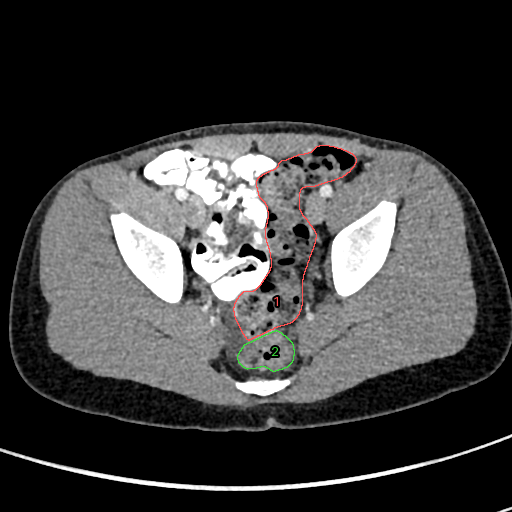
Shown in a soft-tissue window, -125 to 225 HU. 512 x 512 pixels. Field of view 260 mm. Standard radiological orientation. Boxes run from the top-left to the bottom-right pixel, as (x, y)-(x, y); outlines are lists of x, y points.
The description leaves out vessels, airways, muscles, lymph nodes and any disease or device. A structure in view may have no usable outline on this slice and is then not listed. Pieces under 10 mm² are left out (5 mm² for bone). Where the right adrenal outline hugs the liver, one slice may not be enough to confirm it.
Axial CT, boy, 8 years old, with contrast.
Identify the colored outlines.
1: large intestine
2: rectum
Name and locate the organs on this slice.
Small intestine: outline (173, 148) (193, 150) (221, 159) (236, 159) (259, 152) (275, 160) (273, 167) (254, 179) (256, 196) (266, 211) (263, 237) (269, 267) (254, 288) (242, 289) (231, 301) (220, 299) (191, 265) (192, 251) (208, 222) (209, 206) (184, 187) (158, 185) (144, 175) (150, 161)
Large intestine: outline (319, 145) (346, 150) (355, 156) (356, 162) (342, 177) (300, 190) (299, 208) (316, 233) (302, 280) (301, 309) (292, 322) (248, 340) (235, 319) (234, 303) (243, 291) (254, 290) (271, 266) (265, 238) (268, 212) (258, 195) (256, 180) (274, 169) (281, 160) (310, 152)
Rectum: (237, 330)-(294, 371)
Skeleton: outline (122, 212) (142, 225) (168, 237) (178, 247) (182, 262) (183, 283) (181, 297) (176, 302) (166, 301) (155, 294) (135, 275) (124, 260) (111, 222) (113, 214); (236, 380)-(289, 395); outline (384, 200) (396, 206) (393, 233) (385, 259) (381, 267) (358, 290) (342, 296) (337, 292) (333, 281) (332, 243) (344, 228)
Outer skin contour: outline (265, 121) (310, 122) (402, 142) (427, 153) (449, 169) (472, 196) (510, 276) (510, 357) (479, 383) (425, 405) (376, 419) (311, 430) (215, 433) (158, 429) (70, 409) (33, 390) (19, 374) (12, 358) (8, 317) (12, 281) (24, 232) (45, 194) (84, 162) (153, 138) (214, 124)